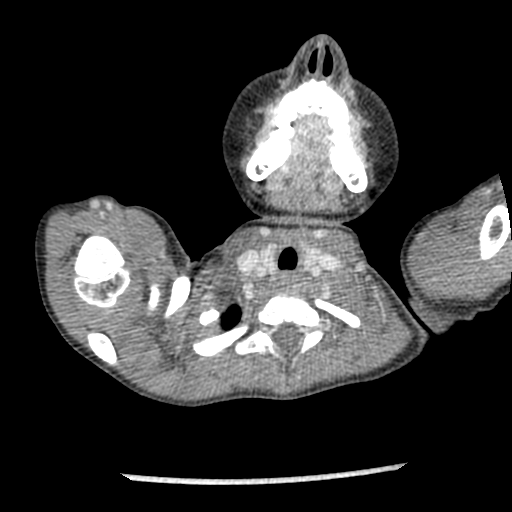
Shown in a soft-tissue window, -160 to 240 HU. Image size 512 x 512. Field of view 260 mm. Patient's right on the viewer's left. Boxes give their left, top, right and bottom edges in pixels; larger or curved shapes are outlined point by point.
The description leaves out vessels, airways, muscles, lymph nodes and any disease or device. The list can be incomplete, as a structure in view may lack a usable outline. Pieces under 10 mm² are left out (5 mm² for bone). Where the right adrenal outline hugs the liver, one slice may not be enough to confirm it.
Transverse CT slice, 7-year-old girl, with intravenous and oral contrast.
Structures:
| Label | Position |
|---|---|
| Right lung | outline (231, 304) (236, 304) (239, 306) (241, 310) (241, 316) (239, 321) (234, 326) (228, 329) (223, 329) (220, 325) (220, 317) (226, 308) |
| Vertebral canal | outline (286, 326) (292, 326) (296, 328) (301, 334) (301, 338) (298, 344) (292, 350) (285, 350) (280, 348) (274, 340) (274, 334) (280, 328) |
| Esophagus | left=277, top=272, right=298, bottom=287 |
| Bone | outline (92, 236) (101, 236) (109, 240) (123, 259) (121, 267) (128, 272) (129, 282) (127, 286) (116, 297) (115, 303) (107, 307) (88, 303) (80, 296) (74, 284) (78, 276) (75, 266) (79, 251) (84, 242); outline (91, 333) (100, 333) (108, 338) (111, 342) (116, 356) (116, 360) (114, 363) (110, 363) (104, 360) (98, 356) (91, 348) (88, 341) (88, 335); left=149, top=285, right=159, bottom=309; outline (182, 276) (186, 277) (189, 281) (189, 292) (185, 301) (173, 313) (166, 316) (166, 311) (170, 302) (173, 283) (177, 278); outline (242, 326) (246, 326) (246, 330) (238, 338) (211, 356) (200, 355) (196, 352) (193, 347) (195, 343) (200, 342) (206, 338) (220, 335); left=199, top=309, right=218, bottom=325; outline (258, 331) (262, 331) (269, 336) (272, 342) (273, 352) (271, 352) (268, 349) (268, 347) (265, 346) (265, 350) (262, 352) (256, 351) (242, 354) (238, 353) (236, 351) (237, 344) (247, 339); outline (312, 79) (317, 82) (323, 80) (340, 96) (351, 116) (348, 123) (353, 131) (350, 134) (355, 136) (353, 143) (361, 156) (367, 179) (365, 188) (360, 192) (351, 191) (331, 168) (328, 154) (329, 136) (333, 131) (327, 119) (316, 113) (304, 114) (290, 122) (295, 130) (290, 140) (293, 147) (283, 166) (257, 181) (246, 173) (247, 163) (258, 144) (278, 128) (269, 123) (273, 117) (270, 110) (287, 93); outline (278, 295) (285, 295) (286, 297) (293, 297) (303, 300) (317, 313) (319, 318) (318, 325) (299, 325) (293, 321) (285, 320) (276, 325) (273, 325) (261, 321) (258, 317) (258, 314) (272, 298); left=302, top=330, right=322, bottom=351; outline (317, 299) (328, 302) (356, 316) (359, 320) (359, 325) (357, 327) (352, 327) (342, 319) (318, 307) (315, 303); outline (497, 205) (502, 205) (506, 208) (509, 221) (508, 235) (503, 245) (491, 257) (483, 259) (481, 256) (479, 239) (481, 228) (486, 215) (492, 208) |
| Body surface (skin) | outline (315, 38) (326, 38) (337, 47) (351, 71) (384, 102) (395, 125) (398, 140) (395, 173) (386, 189) (356, 224) (359, 241) (372, 265) (386, 278) (395, 280) (399, 273) (402, 245) (411, 228) (427, 214) (453, 202) (478, 184) (492, 181) (500, 187) (510, 207) (510, 292) (487, 311) (436, 331) (411, 361) (377, 379) (294, 399) (248, 398) (192, 407) (144, 397) (78, 353) (50, 319) (40, 294) (35, 263) (35, 238) (40, 220) (58, 204) (107, 196) (159, 215) (190, 252) (198, 254) (211, 249) (228, 236) (246, 215) (222, 150) (224, 125) (232, 104) (248, 83) (285, 64) |